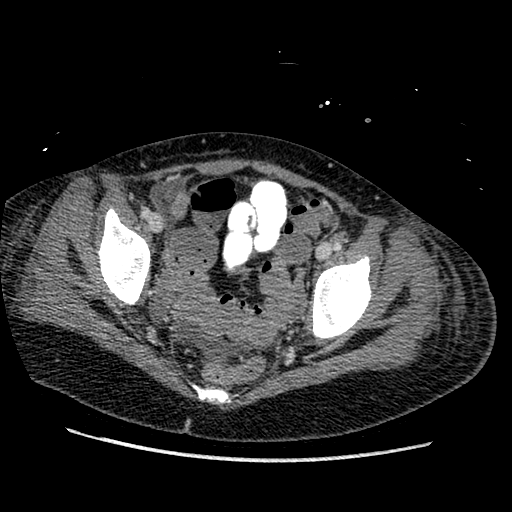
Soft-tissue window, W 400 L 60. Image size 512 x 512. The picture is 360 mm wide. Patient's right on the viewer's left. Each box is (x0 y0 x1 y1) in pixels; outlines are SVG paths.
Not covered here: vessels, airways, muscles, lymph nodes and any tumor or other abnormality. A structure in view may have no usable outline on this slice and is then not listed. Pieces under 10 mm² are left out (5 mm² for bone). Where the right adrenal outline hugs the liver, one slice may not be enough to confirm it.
Axial CT, girl aged 12, IV and oral contrast given.
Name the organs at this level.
Large bowel, gonad, rectum and small bowel.
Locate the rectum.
Outline M252 355L261 356L264 358L266 363L265 369L258 377L246 383L234 386H222L206 380L202 375L201 365L206 360L216 358H236L240 356Z.
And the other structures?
Large bowel: outline M220 176L234 178L250 189L245 198L230 207L216 232L219 249L208 273L217 290L248 299L260 297V267L271 255L288 219L290 207L298 200L319 195L338 217L336 224L319 237L311 250L304 275L306 293L302 308L264 348H230L203 337L180 315V295L164 274L168 238L162 217L150 200L151 186L167 178Z
Gonad: outline M160 287L163 289L165 293L167 310L159 325L155 326L150 316L149 303L153 294Z
Small bowel: outline M267 180L276 181L283 187L286 217L272 247L248 260L254 267L255 274L251 277H238L229 273L223 262V243L229 233L228 214L237 202L248 199L255 184Z
Bone: outline M110 209L117 214L122 224L145 241L150 254L149 267L142 290L133 303H127L111 292L101 274L98 252L104 234L106 213Z; outline M194 386L198 387L201 390H221L227 394V398L222 402L216 398L210 400L207 397H205L201 399L199 397L198 391Z; outline M365 256L369 259L370 298L364 311L351 327L338 335L326 338L315 335L312 318L313 295L318 278L331 267L355 263Z
Body surface (skin): outline M204 132L259 134L315 150L364 177L457 243L483 272L495 304V339L480 370L448 395L375 429L314 443L285 442L271 446L213 443L143 429L91 411L40 385L20 354L1 295V217L6 204L21 190L47 178L80 170L138 146Z